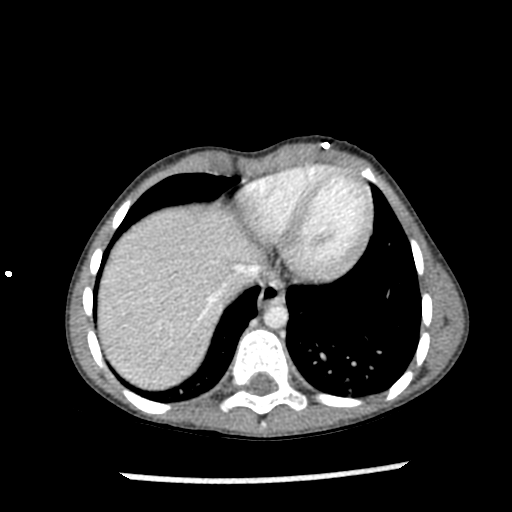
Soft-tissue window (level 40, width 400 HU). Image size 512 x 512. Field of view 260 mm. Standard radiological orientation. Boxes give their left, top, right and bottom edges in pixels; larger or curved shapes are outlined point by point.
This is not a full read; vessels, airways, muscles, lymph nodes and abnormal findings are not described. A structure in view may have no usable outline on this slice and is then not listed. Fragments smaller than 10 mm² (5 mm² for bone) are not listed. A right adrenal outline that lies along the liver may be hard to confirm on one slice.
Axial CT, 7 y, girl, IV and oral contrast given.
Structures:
[{"structure": "liver", "location": ["outline (212, 203) (226, 204) (240, 216) (257, 239) (272, 271) (262, 280) (253, 272) (244, 276) (247, 288) (220, 312) (205, 353) (188, 377) (164, 389) (135, 385) (110, 362) (100, 338) (99, 291) (110, 254) (121, 237) (146, 217) (169, 208)"], "area": "55.7 cm²"},
{"structure": "right lung", "location": ["outline (186, 172) (235, 176) (238, 182) (232, 190) (209, 203) (180, 205) (155, 211) (131, 226) (112, 243) (128, 210) (142, 193) (170, 175)", "outline (255, 286) (259, 288) (257, 314) (241, 335) (233, 358) (216, 385) (196, 397) (173, 402) (150, 399) (131, 387) (148, 391) (164, 390) (187, 378) (202, 361) (225, 307) (243, 291)"], "area": "18.3 cm²"},
{"structure": "heart", "location": ["outline (316, 164) (351, 170) (366, 181) (372, 201) (372, 221) (365, 247) (347, 271) (325, 282) (302, 283) (294, 279) (256, 234) (238, 209) (234, 196) (254, 180) (293, 167)"], "area": "30.8 cm²"},
{"structure": "spinal canal", "location": ["outline (256, 375) (270, 376) (274, 382) (273, 389) (268, 393) (257, 393) (253, 391) (250, 388) (250, 380)"]},
{"structure": "esophagus", "location": ["left=258, top=284, right=281, bottom=305"]},
{"structure": "left lung", "location": ["outline (374, 188) (391, 209) (411, 251) (420, 306) (417, 343) (401, 374) (383, 389) (372, 389) (367, 373) (363, 374) (361, 385) (348, 375) (336, 382) (332, 377) (336, 369) (328, 365) (328, 355) (321, 349) (311, 365) (321, 366) (323, 379) (313, 383) (298, 368) (288, 349) (286, 337) (290, 311) (286, 295) (293, 286) (330, 286) (360, 261) (374, 234) with a hole (346, 354) (358, 361) (355, 369) (344, 358)"], "area": "38.7 cm²"},
{"structure": "bones", "location": ["left=82, top=287, right=92, bottom=315", "left=87, top=331, right=102, bottom=366", "left=90, top=249, right=101, bottom=274", "left=112, top=201, right=129, bottom=227", "outline (125, 390) (146, 400) (167, 405) (169, 406) (169, 408) (163, 413) (146, 412) (135, 406) (126, 397) (124, 394)", "outline (256, 330) (265, 330) (273, 334) (281, 344) (287, 366) (288, 385) (305, 398) (306, 403) (303, 408) (297, 410) (286, 403) (279, 403) (264, 413) (258, 413) (241, 405) (227, 410) (222, 408) (226, 400) (240, 391) (265, 396) (279, 389) (277, 382) (266, 371) (253, 373) (243, 384) (235, 381) (234, 366) (240, 343) (247, 334)", "left=319, top=394, right=360, bottom=407", "left=361, top=168, right=375, bottom=181", "left=387, top=372, right=412, bottom=399", "left=412, top=240, right=423, bottom=273", "left=416, top=333, right=429, bottom=364", "left=422, top=294, right=432, bottom=325"]},
{"structure": "skin surface", "location": ["outline (307, 135) (348, 142) (376, 159) (400, 189) (447, 262) (461, 288) (468, 312) (467, 337) (451, 368) (424, 393) (372, 421) (332, 433) (282, 440) (237, 439) (208, 431) (174, 429) (138, 418) (96, 392) (81, 376) (70, 355) (66, 339) (66, 301) (78, 260) (108, 210) (145, 170) (177, 152) (197, 147) (255, 150)"]}]